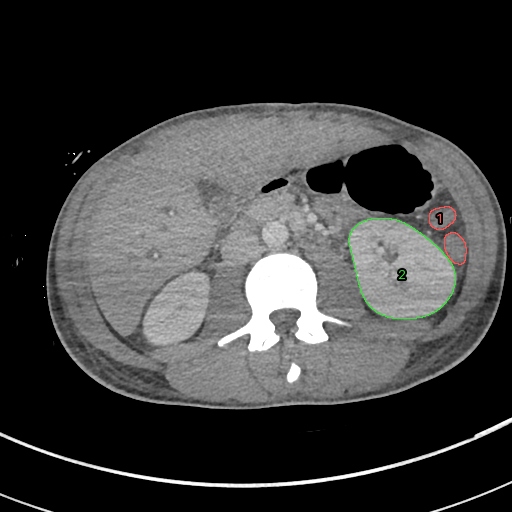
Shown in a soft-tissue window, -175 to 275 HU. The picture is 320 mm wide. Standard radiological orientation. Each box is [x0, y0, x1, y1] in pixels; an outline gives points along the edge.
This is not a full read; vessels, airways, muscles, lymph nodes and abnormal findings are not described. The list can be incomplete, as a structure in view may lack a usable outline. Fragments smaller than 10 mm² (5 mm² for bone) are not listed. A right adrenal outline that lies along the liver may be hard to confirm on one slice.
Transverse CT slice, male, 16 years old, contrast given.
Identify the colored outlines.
1: large intestine
2: left kidney
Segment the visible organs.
Liver: outline 268,118 343,123 379,130 388,137 312,164 275,173 254,189 252,198 228,191 209,178 201,178 197,182 201,203 217,226 211,247 197,265 173,275 153,291 134,330 128,335 120,334 100,309 86,261 90,224 116,176 134,160 191,132 231,122; 97.0 cm²
Gallbladder: [209, 193, 236, 225]; 2.9 cm²
Stomach: outline 392,141 411,149 437,182 434,200 417,214 394,217 372,213 342,196 317,195 304,182 304,170 310,166 373,144; 27.3 cm²
Pancreas: outline 281,193 291,193 295,196 295,204 303,214 307,225 307,229 302,235 295,235 289,222 283,217 255,219 249,214 248,208 256,200; 5.5 cm²
Duodenum: outline 277,175 285,176 289,178 291,182 283,189 269,195 262,196 256,192 256,190 262,184; 1.8 cm²
Small intestine: [299, 230, 329, 252]; [312, 197, 367, 228]; 6.3 cm²
Large intestine: [429, 206, 456, 229]; [444, 232, 466, 264]; 4.3 cm²
Right kidney: outline 190,272 204,273 209,278 207,304 201,322 196,330 185,339 157,346 142,331 148,309 156,295 168,283 178,276; 13.8 cm²
Left kidney: outline 371,218 404,222 435,244 451,262 455,284 451,295 439,309 422,317 392,318 376,312 365,301 348,238 358,223; 31.9 cm²
Bones: outline 275,253 295,255 311,268 317,287 317,310 342,323 323,321 321,326 327,339 308,343 295,335 300,311 293,307 282,307 273,310 268,316 279,339 266,350 250,351 249,333 220,346 218,342 222,338 243,327 251,319 246,279 259,260; [287, 363, 300, 382]
Skin surface: outline 252,102 334,102 369,108 438,134 458,147 477,166 491,186 505,218 509,255 493,320 480,342 464,359 436,377 374,399 330,405 213,409 153,403 122,395 91,377 69,355 56,335 50,316 46,264 56,219 77,180 112,149 164,120 203,108